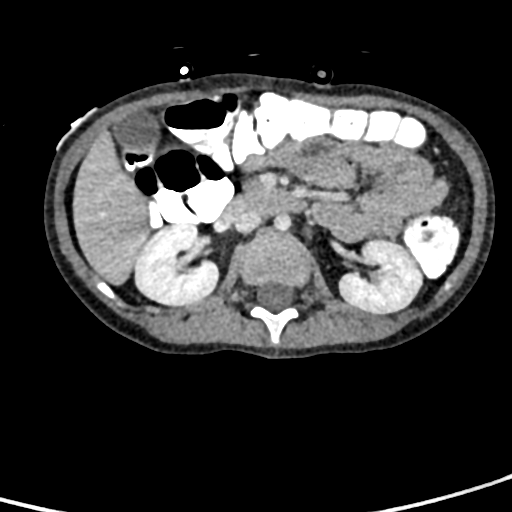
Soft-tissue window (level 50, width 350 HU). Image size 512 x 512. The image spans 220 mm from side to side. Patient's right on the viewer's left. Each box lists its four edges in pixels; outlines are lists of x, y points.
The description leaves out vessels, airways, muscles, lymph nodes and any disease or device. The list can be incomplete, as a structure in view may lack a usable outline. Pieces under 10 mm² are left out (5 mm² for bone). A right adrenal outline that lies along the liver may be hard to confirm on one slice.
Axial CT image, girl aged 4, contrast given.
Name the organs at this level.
Liver, gallbladder, small intestine, large intestine, right kidney, duodenum, pancreas, spinal canal and left kidney.
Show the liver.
Outline (104, 131) (109, 133) (131, 184) (146, 200) (150, 218) (147, 235) (127, 279) (121, 285) (105, 280) (89, 263) (78, 241) (73, 218) (78, 173) (90, 148).
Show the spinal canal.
At left=257, top=282, right=292, bottom=312.
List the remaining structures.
- Gallbladder: left=115, top=110, right=159, bottom=149
- Small intestine: left=120, top=148, right=154, bottom=172; outline (325, 134) (340, 141) (389, 142) (420, 153) (434, 165) (434, 175) (447, 181) (447, 198) (434, 210) (406, 219) (397, 236) (344, 242) (315, 221) (311, 204) (357, 200) (371, 188) (371, 176) (355, 172) (356, 182) (352, 187) (326, 188) (314, 185) (286, 168) (256, 173) (244, 173) (240, 169) (248, 157) (267, 156) (269, 150) (286, 137) (302, 142)
- Large intestine: outline (221, 92) (238, 95) (274, 92) (321, 107) (397, 111) (420, 121) (426, 129) (427, 138) (420, 148) (413, 150) (390, 140) (341, 139) (327, 132) (298, 140) (287, 134) (264, 154) (251, 154) (233, 168) (229, 178) (235, 191) (213, 221) (174, 221) (152, 229) (150, 203) (134, 185) (132, 175) (151, 164) (159, 149) (171, 139) (160, 119) (163, 107); outline (422, 214) (447, 215) (456, 222) (459, 228) (459, 242) (455, 254) (446, 270) (436, 279) (424, 274) (403, 240) (404, 225) (410, 219)
- Right kidney: outline (175, 223) (189, 223) (195, 226) (197, 238) (190, 249) (180, 250) (175, 255) (172, 263) (174, 270) (189, 270) (204, 260) (213, 261) (218, 269) (215, 288) (202, 299) (181, 306) (165, 305) (149, 299) (140, 292) (134, 277) (135, 263) (145, 244) (157, 231)
- Duodenum: outline (268, 191) (280, 192) (292, 198) (301, 200) (305, 202) (306, 206) (299, 212) (283, 211) (269, 217) (264, 217) (256, 213) (245, 213) (240, 215) (228, 228) (222, 231) (217, 231) (213, 228) (213, 225) (220, 214) (240, 192) (261, 193)
- Pancreas: left=242, top=176, right=263, bottom=191
- Left kidney: outline (378, 239) (392, 241) (402, 246) (414, 259) (423, 277) (413, 300) (405, 308) (391, 313) (373, 313) (355, 307) (344, 300) (338, 290) (339, 281) (346, 273) (354, 274) (372, 284) (377, 284) (382, 279) (382, 266) (376, 262) (366, 262) (361, 253) (366, 243)
- Bones: left=98, top=282, right=113, bottom=297; outline (255, 307) (261, 307) (274, 315) (277, 315) (288, 308) (293, 308) (297, 312) (297, 316) (290, 318) (283, 325) (279, 332) (277, 342) (274, 342) (272, 340) (271, 332) (267, 324) (260, 317) (255, 317) (251, 314) (251, 311)
- Skin surface: outline (234, 72) (283, 76) (317, 87) (357, 82) (391, 88) (438, 106) (471, 133) (485, 157) (493, 182) (493, 237) (477, 280) (444, 319) (408, 341) (375, 351) (337, 352) (293, 359) (274, 359) (234, 351) (178, 355) (150, 349) (117, 333) (76, 296) (56, 266) (44, 227) (46, 181) (62, 137) (85, 113) (135, 90) (162, 82) (182, 82) (209, 74)